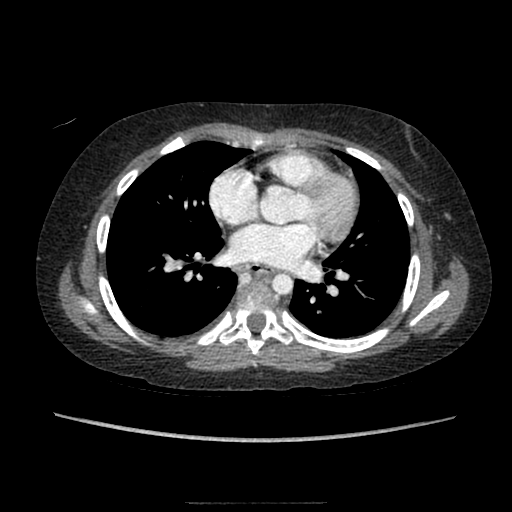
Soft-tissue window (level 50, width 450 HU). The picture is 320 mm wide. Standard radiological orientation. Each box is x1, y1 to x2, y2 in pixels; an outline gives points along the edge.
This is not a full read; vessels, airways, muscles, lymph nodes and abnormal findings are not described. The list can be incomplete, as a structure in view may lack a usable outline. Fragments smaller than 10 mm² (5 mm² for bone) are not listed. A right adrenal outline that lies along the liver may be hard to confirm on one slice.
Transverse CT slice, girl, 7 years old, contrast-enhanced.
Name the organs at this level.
Right lung, heart, esophagus, spinal canal and left lung.
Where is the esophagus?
Outline [251, 262, 267, 264, 273, 268, 274, 272, 272, 274, 253, 274, 248, 270, 247, 267, 248, 264].
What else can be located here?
- Right lung: outline [200, 141, 219, 142, 248, 151, 220, 172, 209, 185, 207, 203, 219, 227, 223, 245, 209, 259, 199, 251, 192, 256, 192, 260, 201, 265, 228, 268, 237, 282, 226, 306, 207, 324, 191, 333, 160, 335, 131, 322, 116, 300, 106, 265, 110, 224, 120, 198, 144, 171, 163, 156] with a hole [164, 253, 188, 263, 181, 270, 165, 272, 162, 268] with a hole [186, 269, 199, 272, 202, 279, 193, 278, 185, 282, 183, 274]
- Heart: outline [290, 147, 319, 150, 344, 162, 357, 182, 357, 214, 344, 239, 320, 259, 295, 264, 259, 261, 236, 249, 224, 235, 210, 207, 210, 187, 217, 176, 245, 158, 267, 150]
- Spinal canal: x1=248 y1=314 x2=264 y2=332
- Left lung: outline [341, 152, 376, 170, 392, 191, 407, 226, 409, 263, 399, 298, 381, 322, 365, 333, 332, 337, 320, 335, 300, 321, 290, 310, 290, 302, 296, 281, 308, 284, 325, 282, 331, 269, 323, 264, 324, 261, 345, 240, 356, 221, 360, 187, 351, 166, 340, 157] with a hole [338, 267, 350, 274, 346, 282, 334, 278, 333, 270] with a hole [330, 283, 339, 290, 335, 297, 325, 292, 325, 286]
- Bones: outline [104, 216, 107, 216, 109, 219, 109, 226, 107, 231, 105, 247, 101, 251, 98, 247, 96, 240, 96, 233, 98, 224]; outline [101, 278, 103, 278, 108, 283, 113, 298, 121, 314, 135, 336, 130, 335, 124, 330, 116, 322, 107, 309, 99, 288, 99, 282]; x1=117 y1=170 x2=137 y2=194; x1=161 y1=137 x2=184 y2=153; outline [244, 309, 249, 311, 246, 317, 246, 325, 250, 332, 249, 339, 261, 340, 263, 342, 258, 349, 257, 353, 252, 353, 252, 350, 247, 344, 248, 340, 245, 338, 237, 338, 227, 344, 223, 343, 220, 340, 220, 336, 222, 334, 221, 332, 210, 343, 204, 345, 199, 342, 200, 339, 212, 331, 223, 319, 226, 313, 229, 312, 231, 316, 231, 324, 222, 330, 223, 332, 227, 332, 235, 324, 235, 316, 237, 312, 239, 310]; outline [265, 310, 268, 310, 275, 315, 275, 320, 277, 324, 284, 329, 292, 338, 288, 343, 285, 343, 273, 336, 268, 336, 265, 339, 262, 337, 261, 332, 266, 325, 266, 315, 264, 313]; outline [284, 311, 302, 327, 324, 338, 334, 340, 351, 340, 368, 336, 380, 330, 384, 330, 385, 334, 380, 340, 369, 347, 353, 352, 335, 352, 319, 349, 304, 344, 296, 339, 293, 332, 283, 323, 281, 316]; x1=347 y1=148 x2=380 y2=168; outline [399, 194, 404, 196, 411, 206, 413, 212, 413, 222, 411, 224, 408, 223, 400, 205, 398, 200]; outline [413, 256, 416, 256, 419, 260, 419, 277, 413, 298, 409, 305, 404, 309, 404, 291, 407, 282, 409, 266]; outline [446, 290, 448, 292, 448, 295, 440, 305, 429, 311, 413, 325, 410, 324, 410, 322, 423, 310, 434, 297]
- Skin surface: outline [183, 102, 348, 104, 389, 114, 417, 129, 454, 170, 467, 195, 488, 253, 491, 293, 486, 312, 476, 330, 452, 353, 417, 371, 380, 383, 341, 389, 168, 389, 102, 371, 77, 358, 47, 324, 36, 289, 36, 252, 50, 204, 70, 166, 103, 130, 132, 114]